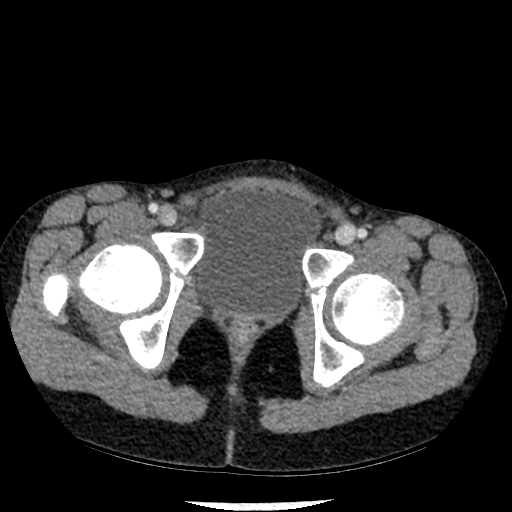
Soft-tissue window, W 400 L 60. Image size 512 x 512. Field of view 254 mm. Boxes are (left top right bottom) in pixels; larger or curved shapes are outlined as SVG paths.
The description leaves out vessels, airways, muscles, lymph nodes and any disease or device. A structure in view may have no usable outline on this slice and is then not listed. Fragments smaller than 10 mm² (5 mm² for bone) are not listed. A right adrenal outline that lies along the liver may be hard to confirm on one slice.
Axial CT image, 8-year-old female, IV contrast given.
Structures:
- Bladder: outline M235 190H263L289 196L311 206L321 217L319 233L300 259L302 287L299 300L285 316L269 317L218 309L204 302L198 293L197 278L205 251L204 209L217 197Z
- Rectum: (229 319 258 358)
- Head of the right femur: (43 274 67 316); outline M115 244L139 246L151 253L159 265L162 277L159 293L149 305L139 311L129 313L110 311L87 297L80 288V274L102 250Z
- Head of the left femur: outline M361 273L376 274L386 279L396 287L403 300V314L396 330L388 337L370 345L358 344L346 338L335 327L331 315L332 299L338 286L347 278Z
- Remaining bones: outline M163 232L196 233L203 238V251L200 258L185 274L177 268L174 273L183 280V285L168 324L162 358L155 367L145 368L131 355L120 331V325L125 320L151 315L159 311L166 302L170 287V273L173 270L152 239L153 234Z; outline M313 248L335 250L353 258L352 262L325 287L322 321L325 330L334 340L357 350L363 357L361 363L327 387L313 378L315 323L311 295H316L320 288L310 286L302 267L306 251Z
- Body surface (skin): outline M250 159L288 162L371 204L439 222L473 242L491 264L505 297L495 343L467 398L446 425L426 442L381 459L315 471L266 472L172 465L115 453L84 441L65 425L35 384L22 359L1 300V237L17 219L38 200L67 188L104 181L160 182L212 166Z